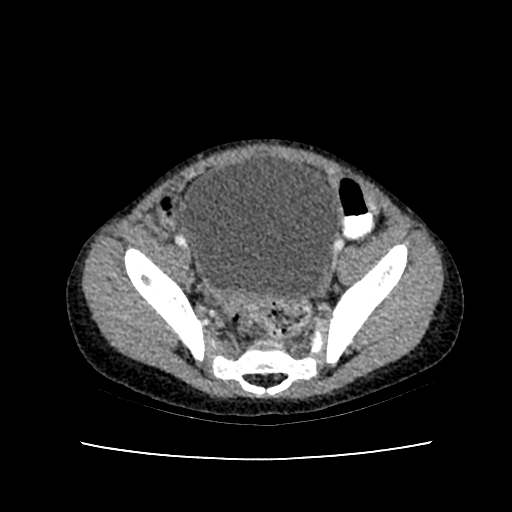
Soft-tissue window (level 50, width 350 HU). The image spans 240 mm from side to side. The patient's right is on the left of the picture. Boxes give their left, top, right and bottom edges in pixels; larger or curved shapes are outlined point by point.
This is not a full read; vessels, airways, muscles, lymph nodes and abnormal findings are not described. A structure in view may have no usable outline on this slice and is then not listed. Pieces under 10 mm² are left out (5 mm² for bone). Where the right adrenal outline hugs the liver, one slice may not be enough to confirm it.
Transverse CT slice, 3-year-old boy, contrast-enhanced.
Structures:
- Small intestine: left=155, top=191, right=179, bottom=230; left=332, top=173, right=380, bottom=241
- Urinary bladder: outline (255, 154) (278, 154) (301, 162) (325, 181) (333, 195) (338, 221) (329, 250) (325, 290) (320, 296) (217, 292) (210, 289) (200, 276) (181, 226) (184, 196) (194, 180) (206, 171)
- Large intestine: outline (227, 293) (307, 298) (313, 306) (313, 313) (304, 331) (293, 339) (276, 340) (269, 337) (245, 339) (237, 334) (216, 304) (215, 297) (218, 294)
- Skeleton: outline (131, 248) (142, 253) (174, 282) (186, 297) (194, 315) (201, 324) (204, 343) (202, 359) (199, 360) (194, 356) (175, 330) (132, 283) (125, 266) (125, 255); outline (251, 350) (263, 352) (278, 350) (294, 360) (312, 358) (315, 360) (315, 374) (307, 379) (296, 379) (285, 389) (276, 393) (270, 394) (265, 391) (257, 394) (245, 390) (236, 379) (223, 379) (214, 373) (213, 364) (217, 356) (234, 362) with a hole (247, 373) (261, 373) (264, 375) (268, 373) (283, 373) (287, 377) (279, 384) (264, 388) (247, 382) (242, 377); left=312, top=332, right=322, bottom=351; outline (397, 245) (404, 245) (407, 251) (405, 266) (400, 278) (371, 311) (338, 358) (332, 363) (328, 362) (326, 360) (328, 331) (336, 306) (346, 291) (361, 280)
- Outer skin contour: outline (246, 139) (291, 140) (326, 150) (389, 190) (435, 233) (453, 259) (463, 291) (459, 331) (451, 348) (437, 363) (409, 379) (348, 403) (312, 413) (269, 417) (211, 415) (171, 406) (109, 380) (89, 364) (75, 341) (66, 304) (70, 272) (86, 241) (109, 218) (178, 163) (213, 146)